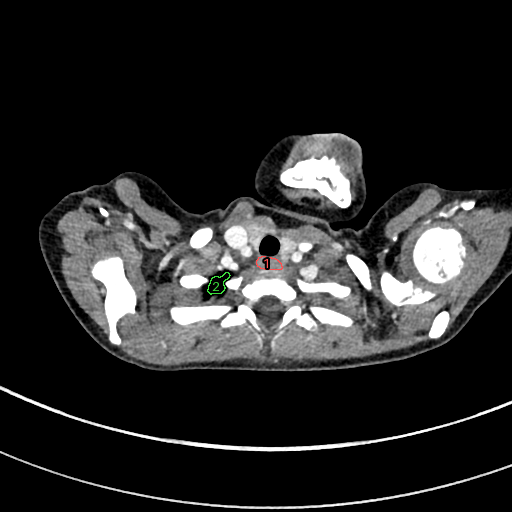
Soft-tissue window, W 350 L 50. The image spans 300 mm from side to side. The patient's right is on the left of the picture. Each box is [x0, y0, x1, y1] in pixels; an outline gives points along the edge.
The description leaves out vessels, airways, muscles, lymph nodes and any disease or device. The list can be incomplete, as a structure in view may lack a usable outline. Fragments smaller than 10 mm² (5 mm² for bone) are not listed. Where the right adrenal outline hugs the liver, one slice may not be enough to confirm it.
Axial CT, 9 y, girl, contrast given.
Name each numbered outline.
1: esophagus
2: right lung
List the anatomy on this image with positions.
- Spinal canal: [254, 295, 282, 322]
- Right lung: outline 225,272 228,272 230,275 223,282 225,287 224,290 221,293 210,294 207,291 207,289 211,278 214,276 219,277; 1.1 cm²
- Esophagus: [256, 256, 282, 269]; 1.0 cm²
- Bones: outline 115,257 118,257 122,261 125,278 135,294 133,313 125,313 115,323 115,330 120,339 118,344 112,342 110,339 109,324 104,306 107,291 106,287 92,274 94,266 99,261; [171, 306, 229, 324]; [180, 274, 206, 288]; [190, 228, 212, 248]; outline 241,305 246,305 253,312 255,315 255,323 258,329 247,318 243,323 239,325 232,325 226,327 222,326 222,321 229,314 237,312 238,307; [226, 277, 241, 289]; [242, 278, 295, 300]; outline 324,156 329,160 332,158 335,161 339,167 340,173 349,182 351,198 350,203 346,207 340,207 315,188 292,187 283,183 280,179 283,172 292,168 298,162 311,158 319,160; outline 292,306 298,306 300,308 300,314 306,314 315,323 315,325 312,325 309,329 307,329 299,325 296,322 297,319 294,317 285,325 280,327 283,321 284,314; outline 299,280 306,283 333,282 349,288 349,293 344,297 338,297 328,291 303,291 298,284; outline 313,307 325,308 337,312 348,317 351,320 351,323 348,326 323,323 313,313 311,309; outline 348,255 353,255 357,257 366,265 368,269 371,286 369,288 363,285 349,266 346,258; outline 384,273 389,274 401,283 410,281 412,283 413,289 419,288 422,293 428,291 433,295 429,299 421,303 404,303 401,305 397,305 391,302 382,290 381,279; [413, 227, 465, 282]; [429, 311, 449, 337]
- Skin surface: outline 325,131 345,134 359,147 368,211 412,184 433,184 456,190 510,186 510,278 451,339 434,349 398,361 345,369 161,371 116,357 80,324 60,294 39,242 40,224 59,201 78,190 131,172 148,177 188,210 213,210 252,191 260,163 280,141 297,134